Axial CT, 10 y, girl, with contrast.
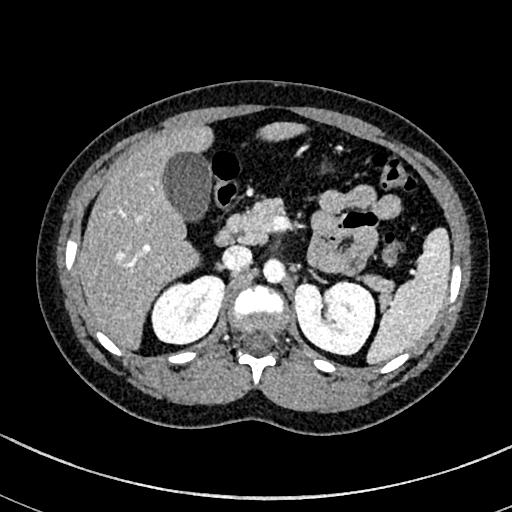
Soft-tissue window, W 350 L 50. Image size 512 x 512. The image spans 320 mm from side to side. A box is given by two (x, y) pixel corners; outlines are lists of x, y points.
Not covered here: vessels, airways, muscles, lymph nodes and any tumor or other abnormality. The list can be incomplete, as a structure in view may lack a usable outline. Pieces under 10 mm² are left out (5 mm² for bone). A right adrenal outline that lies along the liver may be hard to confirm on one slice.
Anatomy:
- Spinal canal: (243, 329)-(273, 355)
- Liver: outline (191, 126) (208, 126) (212, 131) (211, 145) (205, 151) (192, 147) (170, 151) (161, 161) (157, 181) (164, 202) (186, 228) (186, 241) (201, 259) (160, 289) (145, 317) (139, 347) (130, 351) (97, 326) (84, 301) (79, 277) (84, 232) (102, 188) (126, 157) (155, 138); (258, 122)-(307, 142)
- Gallbladder: outline (182, 149) (193, 150) (202, 154) (210, 166) (211, 181) (207, 207) (203, 217) (195, 222) (184, 221) (177, 216) (168, 205) (160, 188) (160, 171) (164, 160) (173, 152)
- Spleen: outline (438, 226) (445, 229) (450, 244) (448, 285) (441, 308) (427, 331) (408, 349) (381, 363) (369, 365) (366, 353) (382, 317) (399, 287) (414, 275) (425, 237)
- Stomach: (316, 155)-(335, 175)
- Pancreas: outline (273, 196) (279, 196) (281, 198) (285, 214) (277, 213) (271, 217) (272, 227) (269, 234) (269, 241) (265, 245) (259, 246) (237, 243) (226, 224) (226, 219) (233, 214) (246, 211) (253, 204) (262, 199); outline (367, 273) (385, 276) (395, 281) (396, 283) (391, 300) (383, 313) (380, 311) (379, 307) (378, 291) (362, 283) (358, 279) (360, 275)
- Duodenum: (213, 225)-(234, 246)
- Small intestine: outline (358, 184) (372, 186) (378, 198) (387, 194) (397, 195) (401, 200) (400, 213) (379, 224) (377, 243) (364, 268) (357, 274) (347, 276) (311, 266) (305, 258) (312, 236) (310, 218) (318, 207) (316, 195) (329, 189) (347, 193)
- Large intestine: (211, 150)-(240, 209); outline (377, 151) (387, 152) (398, 157) (405, 169) (419, 182) (419, 186) (417, 189) (411, 193) (398, 188) (388, 190) (382, 189) (378, 183) (379, 173) (370, 164) (369, 161) (371, 154); (381, 231)-(408, 269)
- Left adrenal gland: outline (308, 268) (328, 283) (322, 283) (318, 281) (312, 276)
- Right kidney: outline (206, 275) (217, 276) (224, 284) (223, 297) (211, 328) (202, 337) (189, 343) (174, 344) (159, 339) (152, 327) (151, 311) (160, 293) (177, 280) (190, 283)
- Left kidney: outline (340, 281) (349, 281) (364, 287) (370, 292) (375, 303) (371, 331) (362, 346) (352, 354) (333, 353) (312, 343) (300, 328) (294, 303) (294, 293) (300, 284) (313, 284) (323, 296) (330, 286)
- Bones: (66, 241)-(76, 268); (97, 332)-(120, 354); (169, 352)-(195, 363); (234, 286)-(282, 313); outline (240, 353) (242, 355) (250, 355) (254, 358) (262, 358) (270, 355) (275, 360) (275, 363) (273, 365) (266, 365) (262, 369) (259, 379) (257, 382) (255, 382) (252, 375) (251, 366) (247, 363) (241, 364) (238, 361); (314, 359)-(334, 371); (381, 354)-(408, 372); (450, 266)-(460, 301)
- Skin surface: outline (236, 80) (279, 80) (322, 86) (364, 98) (396, 112) (421, 129) (452, 158) (469, 180) (481, 204) (489, 241) (489, 283) (475, 336) (460, 361) (435, 388) (403, 411) (371, 427) (339, 435) (306, 435) (258, 421) (199, 429) (168, 427) (145, 421) (108, 401) (78, 375) (54, 342) (42, 315) (36, 287) (38, 236) (50, 196) (73, 160) (107, 128) (148, 104) (194, 88)